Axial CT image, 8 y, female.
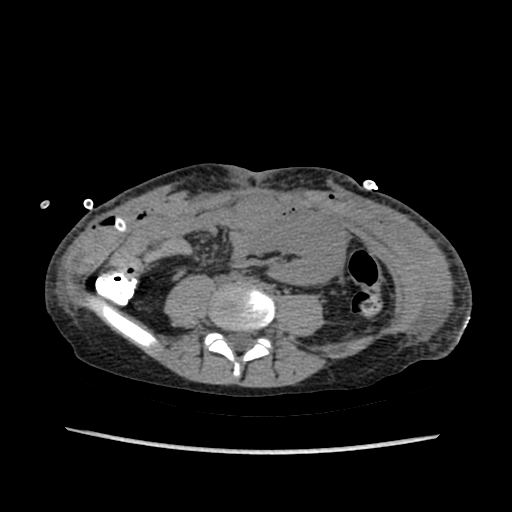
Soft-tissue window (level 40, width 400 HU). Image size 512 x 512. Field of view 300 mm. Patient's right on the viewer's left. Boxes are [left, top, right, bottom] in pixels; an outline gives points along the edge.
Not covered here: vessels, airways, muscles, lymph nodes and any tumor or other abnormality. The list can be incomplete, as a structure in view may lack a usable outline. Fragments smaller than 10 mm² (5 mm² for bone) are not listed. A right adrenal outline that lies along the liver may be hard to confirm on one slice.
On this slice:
[{"structure": "small intestine", "location": ["outline 253,193 261,193 277,201 294,201 336,219 349,233 339,273 327,282 299,287 271,279 255,265 231,267 228,265 231,248 224,225 218,227 219,234 215,237 206,230 186,233 183,237 193,249 190,255 179,253 160,257 138,275 108,263 125,238 146,224 228,207"]},
{"structure": "large intestine", "location": ["[94, 269, 138, 306]", "[346, 247, 384, 318]"]},
{"structure": "bones", "location": ["outline 105,305 147,332 154,339 154,341 148,345 144,345 118,329 103,314 102,308", "outline 213,333 217,333 221,336 221,339 227,345 232,353 232,360 222,353 212,351 209,349 209,346 206,344 205,341 206,337 209,334", "[234, 364, 239, 375]", "outline 260,339 264,339 269,342 269,346 266,348 268,352 259,357 245,360 244,356 246,353 256,344 258,344 258,341", "outline 253,291 259,292 268,297 273,304 273,316 264,325 260,324 267,312 263,311 259,313 257,310 254,311 252,310 253,305 249,303 250,294"]},
{"structure": "skin surface", "location": ["outline 206,162 254,171 290,166 328,168 365,182 376,192 414,210 455,249 469,279 471,312 457,344 442,357 419,361 365,387 264,397 231,397 164,387 121,377 83,361 54,324 44,298 46,273 58,245 74,225 100,203 165,172"]}]